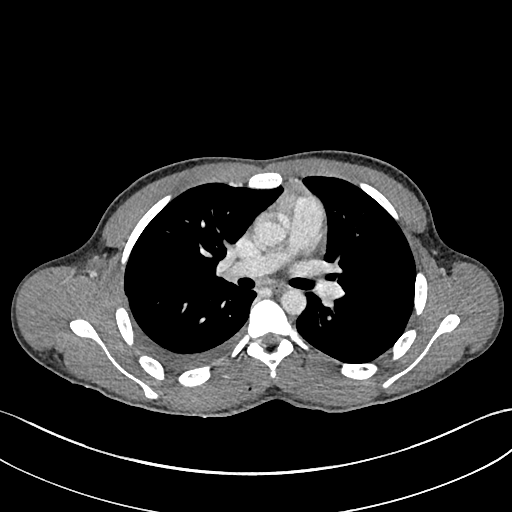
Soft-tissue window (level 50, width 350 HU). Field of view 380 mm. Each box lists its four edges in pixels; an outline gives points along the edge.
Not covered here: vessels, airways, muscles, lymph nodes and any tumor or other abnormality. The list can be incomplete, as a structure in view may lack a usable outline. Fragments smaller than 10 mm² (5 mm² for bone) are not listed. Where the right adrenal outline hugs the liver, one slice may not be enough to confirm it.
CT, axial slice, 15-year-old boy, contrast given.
Structures:
| Structure | Location |
|---|---|
| Spinal canal | left=262, top=333, right=277, bottom=346 |
| Right lung | outline (203, 184) (225, 184) (251, 190) (276, 188) (280, 193) (233, 242) (225, 238) (221, 240) (225, 254) (215, 266) (216, 276) (236, 286) (241, 278) (253, 282) (249, 289) (255, 296) (249, 304) (244, 323) (231, 336) (208, 349) (173, 351) (157, 343) (139, 325) (124, 290) (124, 276) (134, 245) (155, 216) (175, 198) with a hole (202, 219) (206, 222) (204, 228) (199, 226) with a hole (198, 242) (213, 255) (212, 258) (205, 258) (199, 252) with a hole (185, 301) (188, 306) (181, 314) (181, 305) with a hole (203, 315) (206, 320) (198, 325) (197, 321) |
| Left lung | left=291, top=278, right=313, bottom=289; outline (310, 176) (344, 180) (372, 198) (395, 221) (413, 257) (415, 280) (409, 317) (393, 344) (368, 361) (341, 361) (307, 341) (296, 326) (308, 305) (309, 292) (333, 314) (336, 313) (335, 301) (346, 294) (338, 282) (338, 274) (343, 271) (340, 257) (332, 261) (324, 257) (328, 246) (328, 217) (320, 198) (304, 182); left=328, top=274, right=335, bottom=279 |
| Heart | outline (298, 195) (313, 198) (322, 209) (324, 231) (318, 252) (307, 263) (287, 271) (265, 274) (255, 270) (238, 254) (236, 248) (239, 241) (264, 211) (285, 198) |
| Thymus | outline (291, 180) (300, 180) (310, 192) (295, 192) (284, 195) (279, 198) (284, 191) (284, 182) |
| Esophagus | left=270, top=284, right=286, bottom=295 |
| Skeleton | outline (77, 319) (85, 320) (95, 330) (98, 337) (114, 361) (126, 372) (150, 388) (157, 395) (156, 397) (147, 397) (144, 392) (144, 389) (136, 381) (121, 372) (108, 357) (104, 349) (94, 339) (85, 336) (79, 336) (76, 334) (70, 327) (70, 323); left=116, top=308, right=133, bottom=344; outline (166, 196) (169, 196) (168, 201) (146, 224) (135, 240) (126, 259) (122, 262) (122, 255) (125, 245) (134, 228) (147, 211); left=139, top=356, right=163, bottom=379; left=179, top=367, right=209, bottom=386; outline (262, 300) (270, 300) (282, 310) (287, 322) (297, 337) (306, 346) (305, 348) (292, 339) (289, 334) (286, 335) (268, 331) (257, 337) (250, 336) (239, 351) (235, 355) (232, 355) (236, 346) (245, 336) (249, 334) (248, 326) (250, 323) (251, 311) (253, 307); outline (283, 339) (286, 339) (292, 345) (292, 350) (287, 355) (284, 356) (275, 367) (275, 375) (273, 377) (271, 375) (272, 370) (264, 362) (248, 353) (248, 347) (251, 343) (256, 342) (265, 353) (272, 354) (277, 351) (278, 346); left=249, top=173, right=281, bottom=187; left=342, top=364, right=376, bottom=379; outline (361, 184) (367, 184) (377, 190) (391, 204) (397, 214) (397, 217) (394, 217) (380, 203) (367, 193) (361, 187); outline (450, 314) (455, 314) (459, 318) (458, 324) (451, 331) (441, 333) (431, 343) (424, 355) (412, 368) (395, 379) (388, 386) (384, 387) (383, 385) (386, 381) (396, 374) (405, 370) (417, 359) (428, 345) (441, 322) (446, 316); outline (410, 330) (413, 330) (415, 332) (414, 340) (407, 350) (401, 356) (395, 359) (393, 351) (395, 343) (404, 333); left=415, top=274, right=427, bottom=314 |
| Outer skin contour | outline (319, 150) (362, 154) (400, 170) (425, 198) (441, 239) (491, 273) (501, 292) (503, 315) (497, 335) (482, 353) (437, 383) (387, 403) (332, 412) (274, 399) (231, 415) (203, 417) (137, 407) (69, 381) (36, 361) (18, 341) (12, 326) (12, 301) (22, 280) (42, 264) (80, 247) (91, 236) (115, 198) (142, 176) (193, 158) (220, 156) (263, 160) |